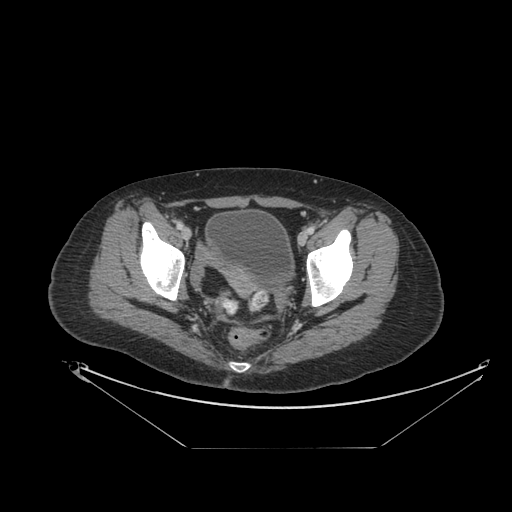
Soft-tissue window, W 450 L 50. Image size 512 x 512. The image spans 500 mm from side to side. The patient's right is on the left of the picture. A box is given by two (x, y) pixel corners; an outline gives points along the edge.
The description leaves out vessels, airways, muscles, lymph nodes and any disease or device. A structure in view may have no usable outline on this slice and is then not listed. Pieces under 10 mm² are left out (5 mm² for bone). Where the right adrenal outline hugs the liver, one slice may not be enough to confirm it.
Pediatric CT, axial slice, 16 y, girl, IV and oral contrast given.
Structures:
| Label | Position |
|---|---|
| Gonads (ovaries) | outline (198, 241) (200, 241) (206, 247) (213, 257) (226, 265) (222, 273) (206, 264) (204, 266) (199, 284) (197, 286) (193, 286) (190, 282) (190, 270) (194, 260) (195, 249); outline (286, 284) (293, 288) (292, 293) (288, 304) (283, 309) (279, 309) (271, 294) (264, 290) (263, 287) (279, 286); 11.5 cm² |
| Urinary bladder | outline (246, 209) (267, 212) (284, 228) (294, 261) (291, 280) (279, 284) (262, 284) (243, 269) (222, 261) (209, 249) (204, 236) (207, 220) (218, 213); 47.6 cm² |
| Large intestine | (220, 293)-(238, 315); (248, 291)-(268, 312); 6.0 cm² |
| Uterus and cervix | (225, 269)-(255, 299); 5.9 cm² |
| Rectum | (227, 327)-(271, 349); 7.1 cm² |
| Bones | (140, 222)-(184, 300); (230, 362)-(249, 371); (306, 229)-(352, 306) |
| Skin surface | outline (237, 167) (285, 168) (318, 174) (361, 186) (392, 204) (420, 232) (439, 271) (443, 315) (434, 335) (402, 361) (345, 383) (299, 393) (243, 393) (182, 381) (124, 353) (83, 343) (59, 325) (48, 303) (52, 267) (77, 222) (96, 202) (122, 186) (146, 178) (189, 170) |